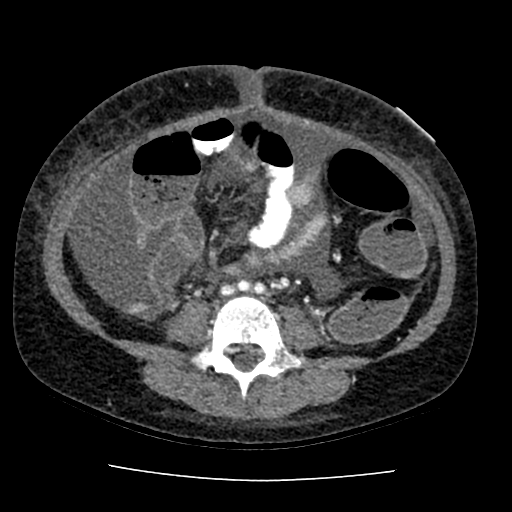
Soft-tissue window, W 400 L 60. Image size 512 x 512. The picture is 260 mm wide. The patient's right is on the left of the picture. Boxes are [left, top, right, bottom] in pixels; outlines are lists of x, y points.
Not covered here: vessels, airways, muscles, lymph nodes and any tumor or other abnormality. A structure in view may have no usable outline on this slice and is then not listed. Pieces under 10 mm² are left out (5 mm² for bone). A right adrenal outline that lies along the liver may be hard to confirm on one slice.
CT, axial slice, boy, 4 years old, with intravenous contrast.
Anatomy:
Large intestine: outline 180,129 188,131 202,164 193,207 205,230 205,243 197,259 176,280 175,299 165,308 150,286 148,271 169,236 171,222 167,220 150,232 146,245 140,249 126,186 130,159 136,146 152,136; outline 348,145 377,156 407,186 411,202 400,213 415,223 428,253 428,262 417,275 402,277 386,272 358,251 357,239 362,230 387,216 354,207 338,198 328,187 324,177 325,164 338,148; outline 368,286 390,287 404,292 409,304 407,314 395,329 375,340 360,344 336,340 328,330 328,316 353,294
Small intestine: outline 219,116 233,120 254,118 280,131 293,151 295,178 300,181 312,175 317,180 318,190 314,199 296,207 291,213 285,234 287,242 316,214 325,212 327,215 320,234 298,255 274,267 234,277 219,275 219,266 234,261 249,248 246,233 260,219 268,186 261,170 248,171 227,153 202,157 197,152 188,128
Bones: outline 241,297 259,301 273,314 283,347 300,362 297,366 286,367 275,376 256,375 248,383 245,395 242,395 238,380 231,374 217,372 211,364 201,368 192,361 206,349 208,352 212,350 212,332 218,313 229,301 with a hole 241,341 257,343 265,353 264,359 246,373 237,370 222,353 228,344
Skin surface: outline 209,64 288,68 349,84 403,111 430,135 444,154 463,187 473,217 477,249 477,318 472,346 462,370 435,399 395,417 325,437 273,444 219,443 167,435 116,419 57,393 28,368 14,334 14,257 24,202 40,168 61,139 111,95 159,72